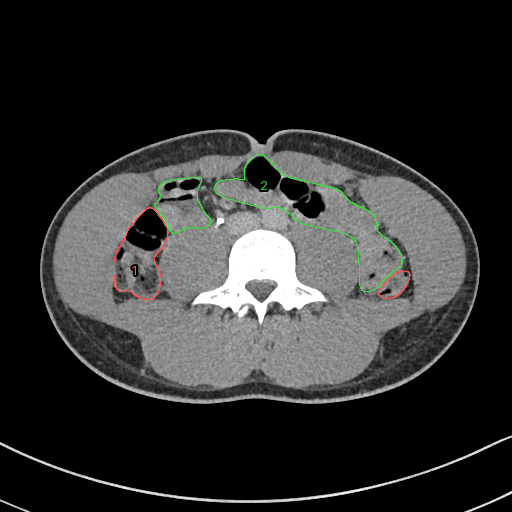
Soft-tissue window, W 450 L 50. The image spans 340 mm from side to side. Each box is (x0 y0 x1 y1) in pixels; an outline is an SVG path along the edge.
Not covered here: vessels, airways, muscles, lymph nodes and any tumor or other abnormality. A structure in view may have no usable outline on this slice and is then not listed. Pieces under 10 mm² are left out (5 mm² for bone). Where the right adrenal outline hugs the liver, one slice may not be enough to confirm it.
Transverse CT slice, boy, 15 years old, contrast given.
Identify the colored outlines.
1: large intestine
2: small intestine
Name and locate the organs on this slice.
The large intestine is at outline M148 207L153 208L159 214L168 232L162 248L154 257L161 281L159 290L152 299L138 297L128 290L119 291L114 286L113 275V261L118 247L131 224Z; outline M398 271L409 272L410 275L406 286L398 295L394 297H381L378 294L379 289L393 274Z. Small intestine: outline M188 177L201 178L197 190V198L211 221L207 226L202 228L189 227L177 233H172L164 218L154 206L160 196L158 187L164 181Z; outline M257 154L267 157L284 175L336 188L351 202L371 212L377 230L399 250L401 266L377 288L363 291L359 285L358 251L353 238L338 231L300 223L279 207L250 205L215 192L214 186L220 180L243 179L246 163Z. Bones at outline M256 229L274 231L287 239L295 255L297 279L319 291L324 301H311L300 308L294 306L288 310L279 302L271 301L266 306L261 322L250 303L240 306V309L247 306L246 312L240 317L229 306L223 308L216 304L193 302L202 292L218 288L225 282L232 246L244 234Z with a hole M252 279L274 280L277 287L264 301L259 302L244 287Z. The skin surface is at outline M218 129L236 130L259 140L290 129L314 130L347 138L406 164L451 199L467 220L475 238L479 280L463 327L430 367L387 391L334 403H296L275 399L182 403L150 397L115 385L87 367L71 351L50 318L40 282L42 246L59 208L90 176L134 150L182 134Z.